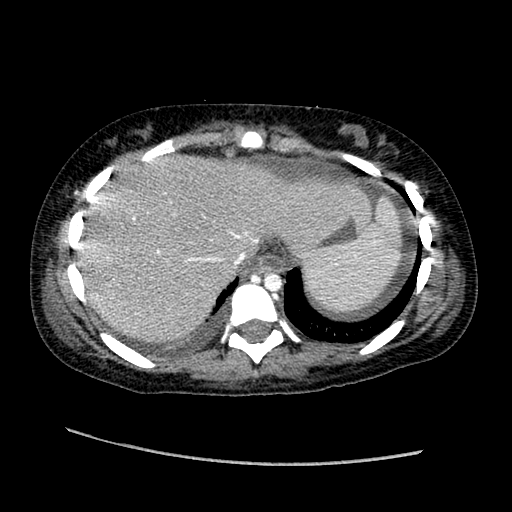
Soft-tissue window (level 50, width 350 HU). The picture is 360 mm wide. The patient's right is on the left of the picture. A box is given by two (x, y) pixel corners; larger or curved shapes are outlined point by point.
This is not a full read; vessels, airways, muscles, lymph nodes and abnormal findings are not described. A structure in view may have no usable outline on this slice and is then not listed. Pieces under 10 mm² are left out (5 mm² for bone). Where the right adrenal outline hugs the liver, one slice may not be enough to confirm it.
Axial CT image, 12-year-old girl, contrast-enhanced.
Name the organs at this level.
Right breast, liver, spinal canal, esophagus, left lung, spleen and left breast.
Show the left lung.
Outline (415, 267) (417, 272) (415, 286) (407, 303) (385, 328) (367, 339) (355, 342) (314, 339) (297, 328) (284, 311) (286, 275) (294, 268) (300, 273) (303, 294) (314, 310) (335, 322) (355, 323) (366, 320) (382, 310) (399, 293); 17.8 cm².
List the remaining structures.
Right breast: outline (170, 105) (180, 105) (186, 109) (190, 119) (188, 129) (142, 147) (122, 151) (91, 177) (84, 175) (78, 169) (74, 154) (95, 133) (135, 112); 19.3 cm²
Liver: outline (167, 154) (207, 157) (290, 178) (340, 180) (366, 192) (371, 203) (371, 217) (361, 233) (348, 219) (305, 252) (294, 251) (276, 235) (266, 239) (227, 283) (211, 310) (192, 331) (167, 342) (136, 339) (108, 322) (90, 297) (82, 265) (84, 233) (94, 201) (112, 180) (139, 164); 160.7 cm²
Spinal canal: (241, 319)-(267, 342)
Esophagus: (246, 261)-(259, 274)
Spleen: outline (382, 195) (389, 199) (396, 212) (402, 236) (401, 253) (393, 275) (375, 298) (359, 307) (341, 311) (321, 305) (308, 287) (305, 260) (324, 248) (359, 237) (371, 224); 31.9 cm²
Left breast: outline (336, 111) (363, 114) (399, 131) (422, 148) (425, 155) (423, 164) (414, 170) (401, 171) (358, 155) (327, 147) (321, 142) (316, 126); 19.7 cm²
Bones: (65, 212)-(83, 247); (67, 264)-(84, 298); outline (107, 168) (112, 168) (109, 173) (107, 181) (92, 196) (91, 200) (88, 200) (85, 197) (85, 191) (87, 187) (97, 175); outline (103, 334) (111, 336) (125, 346) (132, 349) (151, 362) (153, 366) (150, 368) (140, 367) (124, 359) (105, 343) (102, 339); outline (168, 140) (171, 140) (171, 144) (174, 149) (173, 151) (166, 152) (147, 160) (142, 159) (148, 151); outline (274, 330) (277, 330) (281, 333) (283, 338) (282, 341) (266, 352) (257, 363) (243, 350) (229, 345) (229, 337) (233, 333) (236, 333) (250, 344) (256, 344) (263, 343); (230, 284)-(276, 325); (241, 132)-(261, 147); (280, 322)-(297, 341); outline (345, 154) (359, 158) (372, 164) (379, 170) (379, 174) (369, 173) (354, 165) (344, 158) (343, 156); outline (397, 321) (401, 321) (403, 323) (399, 331) (389, 341) (372, 352) (366, 354) (360, 352) (375, 337); outline (406, 182) (411, 182) (416, 186) (415, 189) (423, 200) (423, 203) (421, 205) (423, 211) (417, 209) (410, 199) (405, 188); (417, 258)-(430, 291); (419, 216)-(432, 248)
Skin surface: outline (176, 104) (283, 104) (346, 110) (379, 120) (419, 145) (449, 182) (463, 212) (473, 246) (477, 298) (471, 319) (461, 336) (446, 351) (426, 361) (364, 381) (307, 393) (239, 397) (137, 393) (89, 377) (63, 363) (41, 338) (30, 302) (30, 250) (44, 198) (65, 162) (95, 132) (134, 112)